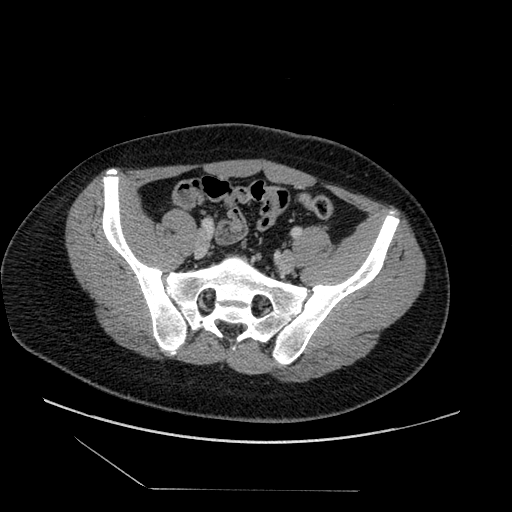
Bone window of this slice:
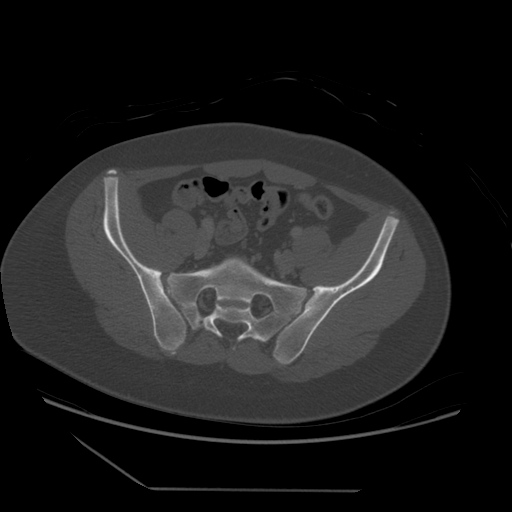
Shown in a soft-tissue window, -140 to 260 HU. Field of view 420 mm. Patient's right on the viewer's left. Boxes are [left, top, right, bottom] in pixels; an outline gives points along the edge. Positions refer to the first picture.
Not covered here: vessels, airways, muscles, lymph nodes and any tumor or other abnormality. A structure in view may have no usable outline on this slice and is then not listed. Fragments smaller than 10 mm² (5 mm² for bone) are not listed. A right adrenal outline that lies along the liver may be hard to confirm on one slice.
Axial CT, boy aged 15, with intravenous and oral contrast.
On this slice:
| Structure | Location |
|---|---|
| Small intestine | outline 201,175 213,175 238,186 245,186 255,178 262,178 273,186 289,188 290,202 263,232 254,228 259,217 259,203 252,200 242,205 240,207 248,227 247,234 235,242 218,245 215,230 227,212 225,203 203,200 191,209 184,209 171,202 173,189 178,181 |
| Large intestine | [295, 191, 334, 221] |
| Skeleton | outline 111,169 116,171 114,175 118,178 120,226 125,242 138,261 162,273 160,278 165,291 166,279 171,272 193,272 236,258 268,278 305,288 306,296 301,302 303,311 315,285 339,284 361,267 388,215 399,221 377,274 343,297 329,311 304,349 289,363 280,363 273,355 274,348 280,333 298,313 292,313 289,320 265,341 252,337 239,341 237,337 248,327 242,322 215,319 220,337 202,325 193,329 185,319 183,342 175,353 171,353 160,346 153,334 151,315 136,274 108,241 103,230 103,179 with a hole 207,287 216,291 217,302 215,309 202,317 195,301 197,294 with a hole 256,293 267,296 274,306 267,316 255,318 251,314 249,304 with a hole 169,294 182,307 183,317 169,300 |
| Outer skin contour | outline 224,122 277,128 343,144 387,171 422,205 445,253 450,283 449,312 433,354 402,386 372,403 325,419 285,424 219,421 172,413 116,397 43,361 16,340 1,290 1,258 20,224 49,190 78,164 116,144 179,128 |